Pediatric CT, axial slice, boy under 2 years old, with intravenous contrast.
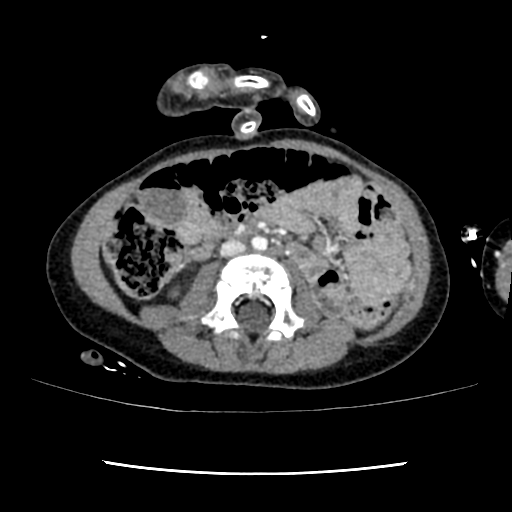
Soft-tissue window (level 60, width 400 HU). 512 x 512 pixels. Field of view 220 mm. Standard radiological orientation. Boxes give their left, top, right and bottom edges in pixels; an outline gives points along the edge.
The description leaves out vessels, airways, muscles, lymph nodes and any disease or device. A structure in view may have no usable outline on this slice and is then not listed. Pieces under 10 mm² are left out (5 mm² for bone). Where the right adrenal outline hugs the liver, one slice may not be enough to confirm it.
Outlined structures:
- Large intestine: outline (125, 200) (138, 206) (154, 224) (172, 228) (188, 248) (186, 259) (160, 290) (146, 300) (135, 299) (119, 288) (102, 252) (109, 218) (115, 207); outline (264, 145) (318, 154) (324, 158) (325, 168) (309, 185) (285, 193) (257, 211) (231, 218) (209, 208) (196, 191) (185, 188) (174, 179) (175, 162); left=350, top=299, right=397, bottom=329
- Small intestine: outline (328, 158) (353, 166) (389, 201) (405, 230) (412, 268) (407, 286) (401, 293) (378, 303) (356, 301) (343, 316) (327, 313) (316, 303) (306, 278) (285, 256) (284, 247) (288, 240) (308, 245) (313, 239) (312, 233) (297, 234) (259, 220) (255, 223) (255, 233) (247, 241) (232, 235) (225, 236) (209, 259) (196, 260) (189, 256) (190, 247) (174, 227) (151, 220) (143, 208) (129, 197) (130, 190) (141, 179) (168, 165) (177, 184) (196, 193) (215, 214) (234, 219) (255, 214) (283, 196) (312, 185) (324, 174)
- Skeleton: left=189, top=72, right=207, bottom=88; outline (250, 254) (259, 254) (273, 260) (287, 274) (291, 289) (291, 309) (303, 320) (303, 324) (289, 337) (282, 334) (278, 340) (268, 339) (272, 331) (269, 326) (276, 309) (271, 298) (261, 292) (253, 295) (244, 292) (231, 302) (230, 311) (237, 327) (217, 332) (213, 326) (202, 322) (202, 318) (216, 305) (218, 300) (216, 286) (228, 263) (235, 257); left=234, top=76, right=265, bottom=86; left=241, top=122, right=254, bottom=133; left=297, top=95, right=315, bottom=115
- Outer skin contour: outline (196, 64) (259, 68) (296, 86) (311, 97) (322, 125) (330, 134) (396, 176) (424, 204) (445, 248) (449, 291) (443, 312) (431, 334) (398, 365) (368, 379) (329, 389) (182, 383) (151, 375) (106, 347) (82, 338) (66, 320) (50, 288) (46, 269) (48, 250) (60, 225) (107, 182) (161, 150) (192, 136) (227, 135) (232, 131) (231, 122) (236, 113) (232, 108) (212, 107) (183, 117) (171, 115) (162, 108) (160, 92) (166, 81); left=474, top=226, right=510, bottom=303